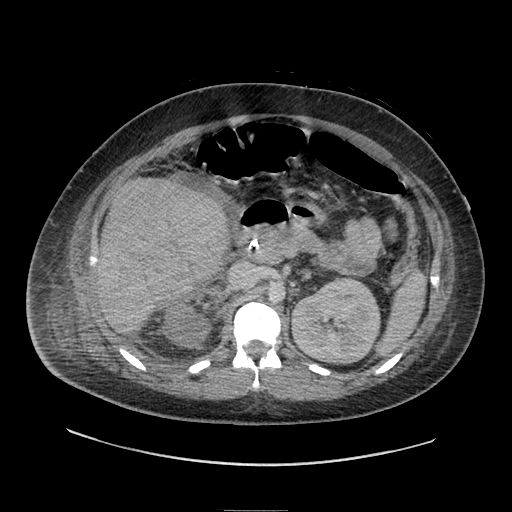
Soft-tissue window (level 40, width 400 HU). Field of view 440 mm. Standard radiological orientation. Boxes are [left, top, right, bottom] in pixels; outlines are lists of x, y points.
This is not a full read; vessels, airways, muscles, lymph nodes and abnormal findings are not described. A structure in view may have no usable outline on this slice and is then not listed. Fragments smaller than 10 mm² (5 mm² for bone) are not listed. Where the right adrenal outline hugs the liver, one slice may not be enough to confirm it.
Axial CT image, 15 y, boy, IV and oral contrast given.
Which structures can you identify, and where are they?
| Organ or tissue | Where |
|---|---|
| Liver | outline 142,176 181,182 214,197 225,212 228,250 219,271 204,286 183,298 159,304 137,332 122,333 108,325 100,308 96,290 98,255 104,223 114,197 124,183 |
| Right kidney | [161, 303, 211, 349] |
| Large intestine | outline 251,120 276,121 329,132 352,142 393,168 409,190 408,199 417,225 417,268 408,270 394,289 390,287 391,270 407,241 403,214 389,197 367,191 305,155 287,174 257,176 235,183 216,179 196,169 192,153 205,134 |
| Duodenum | outline 263,197 284,200 290,221 272,228 262,236 259,241 259,252 263,262 258,263 249,261 240,255 235,245 234,234 236,221 244,208 251,202 |
| Spinal canal | [246, 340, 264, 356] |
| Pancreas | [261, 226, 325, 264] |
| Stomach | [288, 200, 325, 226] |
| Left kidney | outline 344,277 356,280 370,290 379,312 380,325 369,352 357,361 342,364 317,359 303,352 292,335 291,317 300,300 316,293 332,280 |
| Small intestine | outline 362,215 371,216 380,226 388,216 395,217 398,223 396,239 380,255 374,270 364,277 357,277 327,271 316,265 314,259 325,252 328,243 344,240 343,226 345,222 |
| Spleen | outline 413,271 421,272 426,278 425,298 421,312 408,337 393,351 385,356 381,356 376,352 375,347 387,324 395,293 404,279 |
| Bones | [91, 257, 96, 263]; outline 121,349 125,350 135,357 144,366 145,369 136,367 130,363 122,355 120,351; outline 202,360 207,360 209,362 209,365 195,373 189,370 191,366; outline 250,302 262,303 271,308 277,314 280,324 279,332 275,338 276,342 273,345 280,362 279,367 272,368 266,366 261,368 259,366 260,360 272,348 271,344 260,339 251,339 242,346 246,355 257,368 258,385 256,387 253,385 256,373 249,367 235,367 233,364 237,353 234,319 238,310; [309, 364, 329, 375]; outline 397,354 401,355 399,359 390,368 380,373 376,372 377,369; [431, 276, 438, 284] |
| Skin surface | outline 235,82 293,84 361,96 410,124 447,166 471,210 483,256 485,283 479,318 466,350 455,366 425,392 400,405 352,419 293,425 198,423 133,411 91,395 56,377 39,358 26,319 28,269 40,231 70,179 110,135 146,108 174,94 |